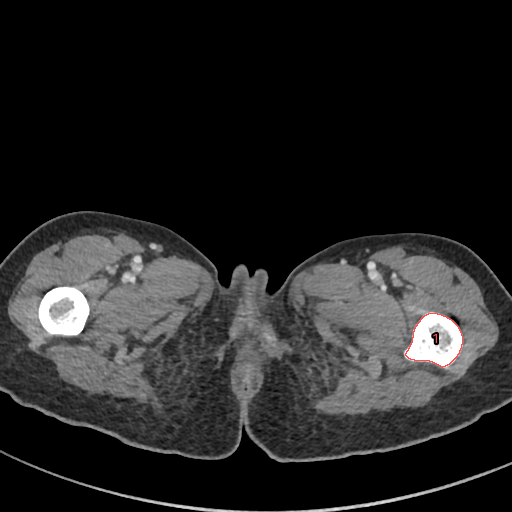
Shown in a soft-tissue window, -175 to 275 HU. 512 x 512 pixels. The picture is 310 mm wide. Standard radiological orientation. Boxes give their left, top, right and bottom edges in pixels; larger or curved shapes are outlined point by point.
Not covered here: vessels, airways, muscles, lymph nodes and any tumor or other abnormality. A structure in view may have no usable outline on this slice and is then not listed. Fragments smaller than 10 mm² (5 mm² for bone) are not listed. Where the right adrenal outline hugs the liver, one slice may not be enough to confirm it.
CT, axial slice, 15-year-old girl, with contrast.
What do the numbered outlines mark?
1: left proximal femur
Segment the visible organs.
Left proximal femur: left=405, top=313, right=462, bottom=367. Other bones at left=38, top=287, right=89, bottom=335. Outer skin contour: outline (81, 211) (105, 212) (157, 224) (186, 240) (223, 276) (244, 268) (262, 273) (273, 284) (280, 283) (314, 254) (352, 238) (415, 232) (454, 240) (474, 252) (510, 290) (510, 403) (462, 429) (411, 447) (296, 463) (274, 459) (250, 442) (244, 442) (228, 455) (216, 459) (147, 451) (26, 407) (0, 390) (0, 262) (45, 222).